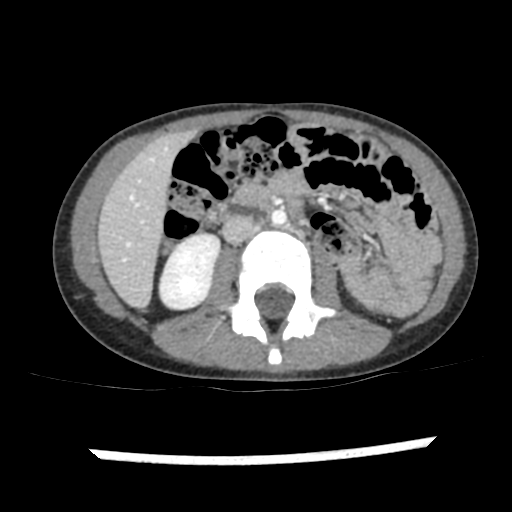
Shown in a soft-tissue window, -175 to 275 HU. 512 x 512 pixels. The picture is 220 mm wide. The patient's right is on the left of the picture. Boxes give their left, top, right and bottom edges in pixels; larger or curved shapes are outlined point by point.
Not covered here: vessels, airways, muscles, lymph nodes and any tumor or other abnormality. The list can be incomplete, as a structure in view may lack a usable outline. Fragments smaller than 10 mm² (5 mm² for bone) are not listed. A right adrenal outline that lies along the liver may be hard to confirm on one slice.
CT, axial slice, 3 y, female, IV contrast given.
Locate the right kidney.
Outline (201, 233) (214, 235) (220, 243) (209, 291) (203, 300) (191, 307) (171, 308) (163, 302) (159, 293) (163, 268) (179, 244).
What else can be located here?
- Liver: outline (187, 130) (196, 132) (178, 150) (170, 164) (149, 301) (138, 308) (116, 291) (104, 269) (98, 241) (102, 206) (117, 176) (144, 147) (162, 136)
- Duodenum: left=220, top=201, right=272, bottom=224
- Small intestine: outline (301, 121) (378, 138) (408, 164) (423, 185) (438, 219) (441, 259) (435, 266) (433, 283) (425, 303) (412, 315) (396, 318) (380, 314) (357, 299) (344, 283) (340, 264) (356, 256) (359, 256) (365, 270) (375, 265) (389, 266) (378, 232) (355, 191) (331, 188) (306, 193) (303, 196) (304, 214) (299, 219) (290, 216) (286, 200) (281, 195) (266, 201) (234, 197) (242, 184) (267, 182) (279, 173) (281, 161) (277, 151) (289, 138) (293, 124)
- Large intestine: outline (263, 114) (280, 116) (288, 123) (289, 135) (275, 151) (279, 161) (275, 176) (254, 181) (236, 177) (231, 182) (228, 197) (210, 211) (202, 229) (162, 254) (164, 214) (176, 155) (205, 130) (243, 124); left=308, top=210, right=361, bottom=261
- Bones: outline (262, 232) (286, 234) (300, 241) (307, 250) (312, 301) (321, 308) (335, 312) (331, 316) (321, 317) (309, 336) (283, 338) (295, 294) (278, 281) (265, 283) (253, 296) (266, 342) (254, 336) (238, 334) (232, 328) (230, 307) (240, 297) (242, 255) (248, 244); left=268, top=348, right=281, bottom=364
- Skin surface: outline (217, 103) (267, 106) (322, 103) (360, 110) (402, 127) (443, 161) (458, 182) (471, 210) (477, 237) (477, 268) (463, 309) (442, 336) (414, 357) (364, 375) (305, 382) (235, 382) (186, 378) (140, 365) (110, 350) (81, 326) (62, 297) (53, 264) (56, 219) (76, 175) (106, 140) (128, 126) (173, 110)